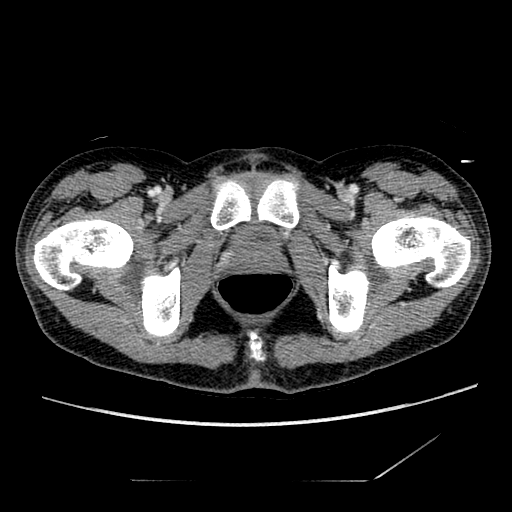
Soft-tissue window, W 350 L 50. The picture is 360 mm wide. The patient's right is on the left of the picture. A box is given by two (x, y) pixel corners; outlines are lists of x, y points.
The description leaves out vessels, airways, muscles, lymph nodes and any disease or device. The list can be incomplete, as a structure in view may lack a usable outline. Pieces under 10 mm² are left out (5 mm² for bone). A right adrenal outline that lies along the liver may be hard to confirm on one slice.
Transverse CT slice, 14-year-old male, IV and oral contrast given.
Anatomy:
Urinary bladder: outline (258, 224) (268, 225) (275, 231) (279, 241) (278, 245) (275, 247) (254, 247) (231, 243) (231, 235) (234, 231) (243, 226)
Rectum: outline (244, 271) (284, 272) (293, 278) (293, 287) (288, 298) (268, 319) (257, 325) (247, 323) (231, 313) (221, 303) (214, 288) (218, 278) (226, 274)
Prostate: outline (239, 248) (272, 252) (279, 257) (280, 267) (278, 270) (233, 268) (230, 264) (231, 256) (234, 250)
Right proximal femur: outline (88, 220) (106, 220) (122, 227) (133, 241) (132, 252) (120, 267) (70, 261) (68, 270) (78, 274) (81, 280) (71, 289) (59, 290) (48, 284) (36, 268) (34, 247) (56, 228) (67, 223)
Left proximal femur: outline (401, 218) (439, 220) (469, 240) (468, 263) (454, 283) (438, 287) (426, 281) (425, 275) (436, 268) (436, 260) (433, 257) (397, 266) (382, 266) (377, 262) (371, 243) (374, 234) (385, 224)
Other bones: outline (174, 268) (177, 268) (180, 272) (179, 322) (171, 333) (156, 335) (150, 333) (143, 323) (143, 282) (145, 278) (149, 276) (167, 276); outline (227, 182) (233, 182) (243, 189) (249, 201) (250, 213) (248, 220) (238, 221) (225, 229) (219, 230) (216, 229) (211, 222) (211, 216) (215, 204) (213, 193) (216, 186) (220, 186); outline (251, 332) (255, 334) (257, 337) (256, 340) (261, 345) (261, 359) (256, 359) (251, 354) (252, 349) (248, 343) (250, 339) (248, 335); outline (279, 180) (290, 182) (297, 187) (295, 201) (298, 211) (298, 221) (293, 227) (290, 228) (267, 219) (260, 219) (258, 214) (258, 204) (268, 186); outline (331, 265) (335, 265) (340, 274) (359, 271) (364, 274) (368, 282) (362, 322) (357, 329) (349, 332) (338, 330) (329, 320) (328, 270)
Skin surface: outline (381, 144) (412, 146) (440, 158) (469, 183) (485, 213) (491, 257) (483, 287) (464, 325) (439, 347) (342, 385) (300, 393) (243, 391) (221, 395) (148, 381) (94, 365) (57, 347) (39, 326) (18, 275) (16, 236) (30, 196) (46, 176) (68, 158) (100, 146) (149, 148) (184, 160) (228, 148) (267, 146) (286, 148) (312, 158) (326, 158) (344, 150)